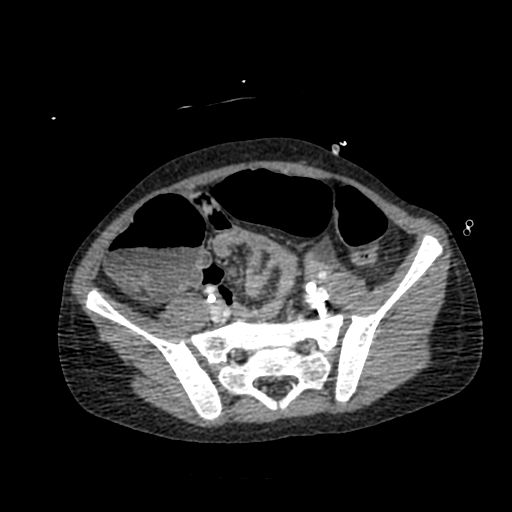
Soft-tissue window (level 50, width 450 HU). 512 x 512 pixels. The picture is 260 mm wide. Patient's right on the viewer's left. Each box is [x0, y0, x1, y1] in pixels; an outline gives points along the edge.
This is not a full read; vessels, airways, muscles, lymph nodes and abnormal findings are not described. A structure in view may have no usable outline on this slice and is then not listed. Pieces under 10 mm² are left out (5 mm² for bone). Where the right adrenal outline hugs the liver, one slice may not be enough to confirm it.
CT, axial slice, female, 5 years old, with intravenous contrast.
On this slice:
The small bowel is at outline 234,229 259,234 295,254 297,268 293,283 274,314 238,317 200,284 201,270 213,261 215,239. Large bowel at outline 253,165 355,186 394,223 396,236 393,243 378,259 361,264 347,259 326,234 302,241 242,223 212,236 195,271 173,299 145,302 131,297 103,259 106,244 127,217 159,190 208,184. Bone: outline 93,290 121,316 141,330 172,343 177,344 183,340 197,364 216,389 221,405 220,413 212,419 200,415 169,362 156,345 140,333 87,307 88,294; outline 326,314 343,317 335,344 323,355 330,365 326,378 319,388 303,389 284,408 280,402 294,388 293,384 299,383 295,375 260,375 252,381 254,388 276,403 277,407 272,409 251,394 231,391 218,377 225,366 243,366 257,349 232,347 225,354 225,361 209,363 191,340 194,335 239,320 247,324 290,324 300,319 318,320 with a hole 306,337 316,339 321,350 311,356 302,356 290,349 296,341; outline 426,235 437,240 442,249 441,252 379,320 354,391 345,401 338,400 336,398 338,365 342,342 352,322 351,317 353,315 367,317 375,313 388,300 411,267. Body surface (skin): outline 252,138 295,138 325,146 335,156 342,154 404,200 434,214 451,231 473,280 483,328 479,365 460,391 416,411 362,429 253,443 198,443 152,435 103,419 87,411 74,398 58,353 58,316 68,267 84,239 158,167 207,146.